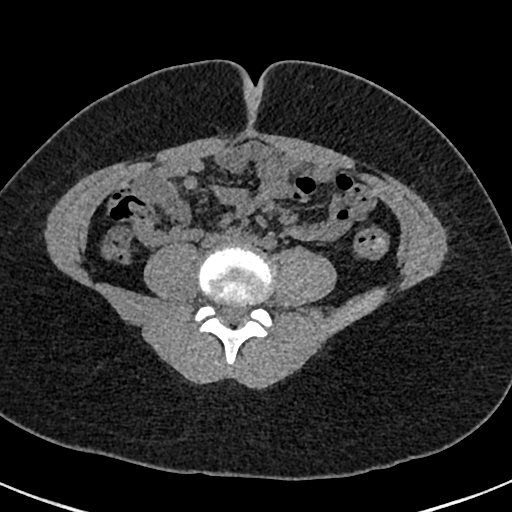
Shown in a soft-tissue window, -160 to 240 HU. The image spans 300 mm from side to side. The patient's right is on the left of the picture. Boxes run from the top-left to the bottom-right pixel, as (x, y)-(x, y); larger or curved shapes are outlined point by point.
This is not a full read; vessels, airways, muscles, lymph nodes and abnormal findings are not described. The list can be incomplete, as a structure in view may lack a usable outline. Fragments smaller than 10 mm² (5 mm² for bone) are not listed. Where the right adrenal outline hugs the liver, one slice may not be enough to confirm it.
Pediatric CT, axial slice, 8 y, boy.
On this slice:
| Organ or tissue | Where |
|---|---|
| Small bowel | outline (192, 158) (202, 158) (206, 164) (202, 171) (195, 174) (199, 183) (197, 188) (191, 190) (186, 187) (182, 176) (172, 177) (169, 181) (186, 202) (193, 225) (204, 230) (197, 241) (173, 241) (151, 247) (138, 238) (130, 223) (112, 221) (108, 217) (108, 200) (123, 185) (151, 169); outline (248, 141) (260, 141) (303, 160) (350, 174) (377, 197) (373, 212) (367, 219) (355, 221) (344, 235) (333, 241) (292, 237) (282, 231) (278, 219) (269, 217) (262, 209) (217, 224) (216, 216) (223, 203) (211, 186) (256, 190) (260, 179) (252, 162) (238, 173) (231, 173) (218, 164) (214, 154) |
| Large bowel | (99, 224)-(134, 264); (352, 222)-(391, 261) |
| Bone | outline (204, 307) (211, 308) (212, 315) (222, 325) (231, 330) (237, 330) (247, 324) (252, 319) (252, 313) (256, 310) (265, 311) (270, 319) (270, 323) (265, 327) (265, 333) (263, 335) (252, 336) (244, 340) (239, 345) (234, 359) (230, 362) (226, 358) (226, 351) (223, 342) (215, 334) (202, 329) (203, 321) (197, 318) (197, 314) (199, 310); outline (232, 248) (256, 255) (267, 266) (273, 288) (266, 298) (254, 303) (240, 304) (222, 299) (216, 300) (204, 291) (200, 283) (202, 266) (213, 254) |
| Body surface (skin) | outline (201, 60) (227, 60) (252, 73) (259, 73) (285, 60) (317, 62) (346, 70) (378, 84) (410, 104) (447, 137) (469, 164) (510, 232) (511, 388) (494, 412) (465, 438) (433, 455) (360, 475) (274, 481) (149, 469) (55, 445) (1, 419) (1, 186) (59, 128) (92, 102) (156, 70) |